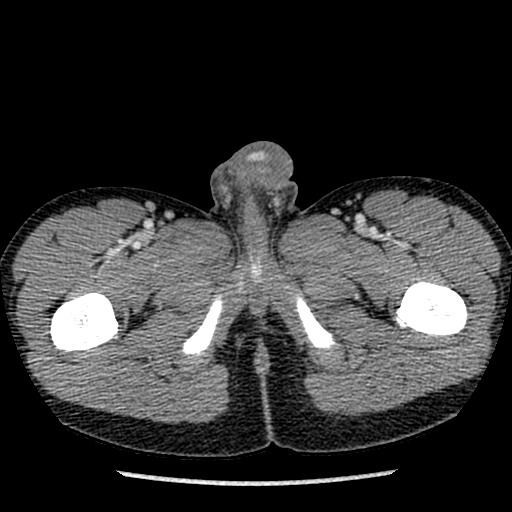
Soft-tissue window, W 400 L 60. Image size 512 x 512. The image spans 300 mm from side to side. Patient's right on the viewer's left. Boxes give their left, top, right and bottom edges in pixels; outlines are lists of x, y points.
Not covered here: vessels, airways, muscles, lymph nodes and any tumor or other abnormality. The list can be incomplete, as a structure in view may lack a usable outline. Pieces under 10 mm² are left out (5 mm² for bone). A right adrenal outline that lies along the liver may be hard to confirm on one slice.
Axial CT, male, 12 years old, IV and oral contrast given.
On this slice:
Right proximal femur: outline (89, 293) (99, 293) (109, 300) (119, 325) (116, 337) (84, 350) (60, 349) (55, 345) (51, 335) (50, 328) (54, 314) (64, 303). The left proximal femur is at outline (419, 282) (449, 288) (461, 297) (466, 309) (466, 319) (462, 328) (453, 333) (435, 334) (406, 327) (399, 322) (397, 310) (406, 291). Other bones at outline (216, 301) (220, 302) (221, 310) (217, 318) (217, 322) (209, 343) (199, 353) (187, 353) (184, 350) (185, 342) (199, 329) (211, 306); outline (299, 300) (302, 300) (305, 303) (315, 320) (330, 334) (332, 342) (327, 347) (316, 346) (308, 337) (297, 308). The skin surface is at outline (260, 141) (272, 142) (287, 153) (298, 196) (305, 203) (358, 180) (419, 176) (460, 188) (490, 214) (510, 239) (510, 298) (491, 355) (473, 390) (455, 415) (433, 431) (394, 445) (339, 455) (307, 455) (271, 448) (232, 459) (193, 460) (132, 453) (75, 433) (46, 402) (20, 355) (1, 298) (1, 249) (43, 204) (83, 188) (142, 188) (203, 206) (210, 199) (211, 179) (216, 168) (242, 147).